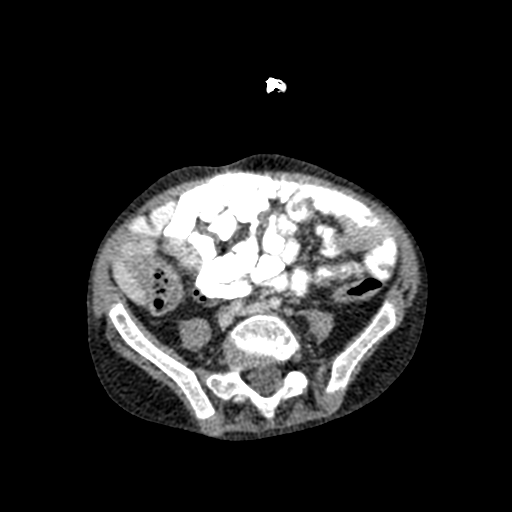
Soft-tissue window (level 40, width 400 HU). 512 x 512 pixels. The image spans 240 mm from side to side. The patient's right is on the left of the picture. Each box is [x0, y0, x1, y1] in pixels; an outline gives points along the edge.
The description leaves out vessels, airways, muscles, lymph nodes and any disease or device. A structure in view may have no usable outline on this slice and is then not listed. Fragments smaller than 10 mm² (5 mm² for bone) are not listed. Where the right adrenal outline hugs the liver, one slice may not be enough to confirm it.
Transverse CT slice, 4-year-old boy, with intravenous and oral contrast.
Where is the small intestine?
Outline 228,171 324,186 363,202 383,220 395,237 397,258 393,274 387,279 365,272 334,281 329,286 313,283 301,296 294,296 287,289 277,292 270,286 256,286 242,298 211,297 195,284 203,265 200,253 188,240 172,235 162,235 156,241 157,249 128,269 113,248 136,217 with a hole 196,217 204,220 207,228 222,241 231,236 238,221 248,222 249,231 220,256 215,251 213,238 200,235 192,228 with a hole 314,219 315,230 322,237 322,246 317,254 333,259 347,250 354,255 364,250 364,256 360,260 319,264 314,270 297,266 295,262 301,245 295,235 301,226.
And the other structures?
- Liver: outline 114,261 120,262 144,290 146,294 146,302 144,304 139,304 135,302 120,288 116,282 112,270 112,263
- Large intestine: outline 165,236 187,242 196,252 201,264 193,285 205,297 217,299 219,301 217,304 208,307 200,306 191,297 185,297 174,309 162,316 155,316 150,312 148,294 131,271 159,249 160,240; [331, 275, 385, 303]
- Bones: outline 118,303 122,305 129,318 149,342 194,374 214,411 211,415 205,418 198,417 190,400 177,382 123,338 109,314 111,309; outline 235,371 237,371 240,379 247,386 264,398 273,396 281,389 284,386 284,380 291,372 301,373 305,377 306,384 300,393 288,397 282,396 273,408 272,415 268,417 249,397 247,396 242,400 236,400 236,396 233,395 228,399 224,399 215,393 206,382 206,380 214,374 228,374; [231, 315, 297, 359]; outline 386,303 390,304 394,310 395,323 362,354 351,370 345,385 333,391 328,391 327,388 332,377 332,369 335,360 365,332
- Skin surface: outline 257,154 288,156 329,170 375,195 403,221 421,251 427,273 425,317 413,355 396,379 373,400 339,418 292,433 252,440 225,440 138,417 107,393 90,354 86,296 97,249 124,208 162,176 188,166 226,164